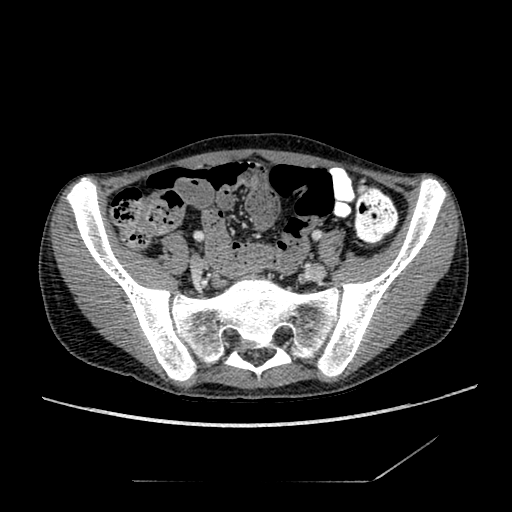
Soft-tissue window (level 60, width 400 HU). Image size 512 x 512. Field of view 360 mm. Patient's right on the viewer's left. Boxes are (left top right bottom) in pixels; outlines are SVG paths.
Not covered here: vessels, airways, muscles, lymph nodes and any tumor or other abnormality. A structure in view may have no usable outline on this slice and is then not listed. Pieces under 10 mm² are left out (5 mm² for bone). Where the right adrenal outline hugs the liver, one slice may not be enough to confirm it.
Axial CT image, male aged 14, IV and oral contrast given.
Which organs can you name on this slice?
Small intestine and large intestine.
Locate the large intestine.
Outline M127 185L140 188L146 195L172 188L186 204L180 225L171 231L154 236L149 244L139 251L130 249L120 242L107 213L111 196Z; (354 178 398 243); 28.8 cm².
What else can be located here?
- Small intestine: outline M233 160L351 170L357 175L353 211L348 216L332 215L312 230L307 259L297 273L254 271L224 277L204 257L205 232L201 211L189 204L174 187L153 190L147 188L144 181L150 174L165 168L203 169Z; 76.7 cm²
- Bones: outline M83 178L95 186L100 215L114 257L139 285L169 292L168 311L172 328L187 349L188 342L178 333L172 313L174 298L178 294L194 299L214 298L243 280L268 281L296 294L335 288L338 294L336 318L324 333L318 348L308 356L296 354L292 328L281 325L274 330L269 345L246 349L241 334L233 327H226L216 335L222 344L223 355L216 361H206L190 348L187 351L194 363V371L184 380L170 377L144 335L127 294L94 259L80 235L67 196Z; outline M277 348L282 349L288 355L290 361L288 363L269 367L259 374L249 369L236 367L226 363L230 355L233 352H235L244 361L248 362L254 367H259L276 354Z; outline M428 179L435 180L445 193L429 235L382 294L353 357L340 373L326 375L319 368L318 362L339 319L343 284L368 282L381 275L393 263L406 238L422 182Z
- Skin surface: outline M262 133L310 138L392 170L434 174L449 186L463 220L468 271L463 304L448 333L430 349L348 391L302 400L235 398L215 401L169 395L133 379L103 371L71 354L50 326L38 275L44 226L60 190L83 174L129 168L207 138Z